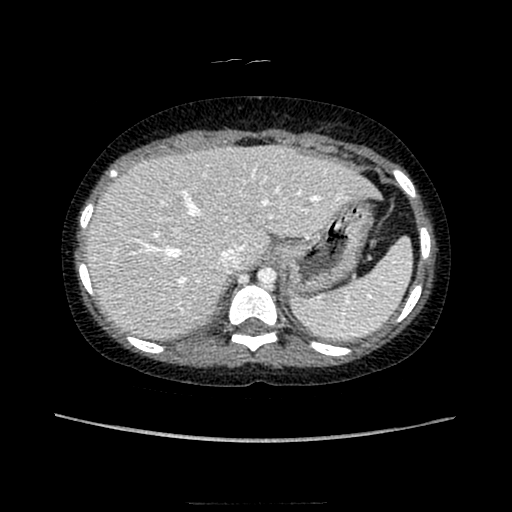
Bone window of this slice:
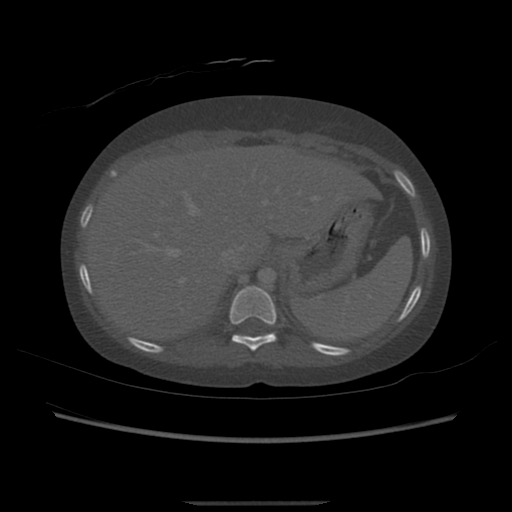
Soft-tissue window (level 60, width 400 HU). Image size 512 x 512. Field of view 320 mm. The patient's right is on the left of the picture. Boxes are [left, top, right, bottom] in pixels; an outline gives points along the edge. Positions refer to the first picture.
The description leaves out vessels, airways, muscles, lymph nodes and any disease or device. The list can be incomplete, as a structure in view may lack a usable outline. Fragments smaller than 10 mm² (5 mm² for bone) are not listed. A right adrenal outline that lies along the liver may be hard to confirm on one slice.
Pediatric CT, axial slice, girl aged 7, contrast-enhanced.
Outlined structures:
- Spinal canal: [240, 319, 266, 334]
- Liver: outline 258,146 280,146 348,168 366,178 379,191 381,199 342,202 320,228 307,235 292,237 270,233 269,242 259,258 249,267 230,275 213,313 198,328 185,335 154,339 118,328 98,302 86,259 93,215 111,184 129,169 154,158
- Spleen: outline 403,235 408,236 412,251 409,280 398,306 379,328 359,339 331,341 312,334 297,320 290,307 291,298 321,294 358,280
- Stomach: outline 356,200 371,203 373,216 367,239 352,270 342,280 325,289 298,295 288,294 286,267 271,256 272,245 279,240 306,240 315,236 342,205
- Bones: [79, 264, 92, 293]; [80, 204, 93, 227]; outline 129,337 134,337 140,340 154,343 158,345 162,350 157,353 144,351 133,345 129,341; [229, 285, 276, 324]; outline 268,333 273,333 276,337 275,340 262,344 254,350 250,349 242,343 232,341 232,336 234,334 248,335 254,337 259,335 262,336; outline 314,342 346,348 349,351 345,354 338,356 327,355 315,349 312,346; outline 396,170 400,171 411,182 415,193 413,196 407,193 397,181 394,175 394,171; outline 416,286 419,286 421,289 417,301 411,310 401,320 398,321 397,320 412,290; [420, 228, 430, 257]
- Skin surface: outline 225,96 287,96 355,110 389,129 419,161 445,212 451,262 447,293 437,323 424,343 410,356 381,371 330,385 258,383 242,387 203,387 152,377 116,363 100,354 81,334 66,298 60,248 66,213 82,178 100,153 140,120 186,102